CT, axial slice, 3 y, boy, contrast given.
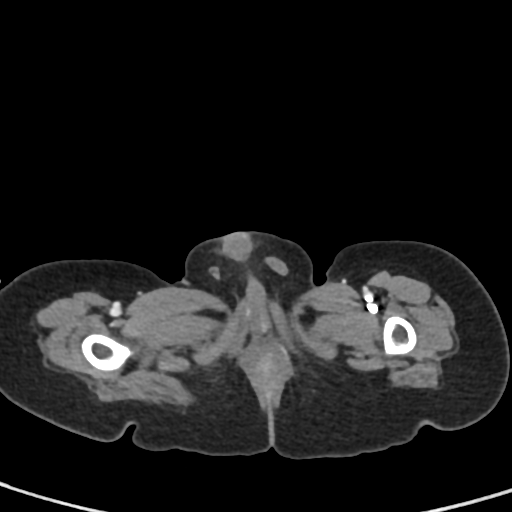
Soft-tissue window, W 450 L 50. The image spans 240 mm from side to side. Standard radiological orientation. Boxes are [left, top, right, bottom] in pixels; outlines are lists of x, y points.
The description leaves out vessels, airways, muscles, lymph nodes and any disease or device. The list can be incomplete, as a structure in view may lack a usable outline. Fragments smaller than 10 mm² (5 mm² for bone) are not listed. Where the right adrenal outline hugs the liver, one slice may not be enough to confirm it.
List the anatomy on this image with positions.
Right proximal femur: [82, 335, 130, 370]
Gonad (testis): [264, 256, 288, 275]
Other bones: [383, 316, 416, 354]
Skin surface: outline 240,231 263,232 287,239 299,246 318,267 327,265 345,248 370,241 416,241 449,252 463,262 483,285 510,335 510,384 485,416 466,427 427,430 401,445 374,453 311,460 275,454 208,456 154,451 121,439 97,441 52,425 1,397 1,283 41,264 68,259 117,260 141,266 163,277 173,277 198,245